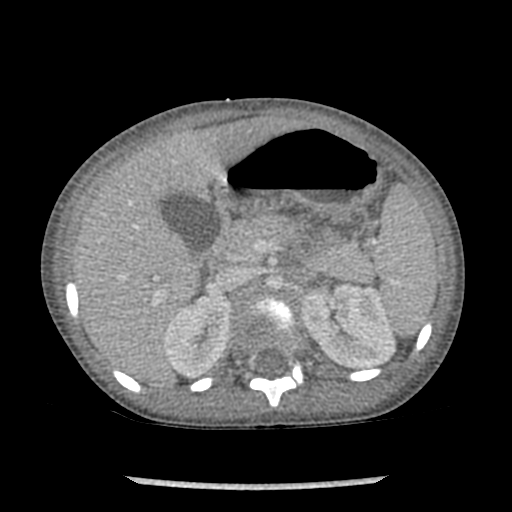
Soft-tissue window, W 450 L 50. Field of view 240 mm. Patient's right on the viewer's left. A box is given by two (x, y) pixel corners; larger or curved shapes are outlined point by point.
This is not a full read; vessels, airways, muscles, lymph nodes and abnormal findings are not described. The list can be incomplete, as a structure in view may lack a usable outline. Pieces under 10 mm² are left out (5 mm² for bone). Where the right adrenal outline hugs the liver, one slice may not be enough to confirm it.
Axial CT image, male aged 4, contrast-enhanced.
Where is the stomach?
Outline (306, 126) (324, 128) (355, 140) (381, 164) (383, 175) (379, 187) (355, 220) (336, 223) (308, 204) (293, 199) (262, 211) (230, 209) (217, 201) (214, 183) (230, 162) (281, 132).
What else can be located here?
Liver: outline (270, 117) (309, 121) (276, 131) (233, 154) (215, 168) (205, 193) (173, 187) (157, 197) (154, 205) (157, 219) (179, 241) (182, 252) (195, 265) (196, 283) (188, 298) (169, 316) (161, 335) (163, 360) (175, 377) (172, 385) (159, 385) (125, 373) (111, 361) (90, 332) (78, 293) (76, 257) (92, 202) (119, 170) (158, 144) (217, 126)
Gallbladder: outline (175, 191) (204, 196) (214, 202) (222, 212) (219, 235) (214, 245) (198, 261) (190, 257) (184, 248) (183, 241) (163, 224) (158, 214) (157, 208) (160, 198)
Right kidney: outline (204, 297) (224, 297) (228, 300) (229, 330) (223, 350) (215, 362) (200, 375) (187, 377) (178, 373) (166, 358) (166, 333) (178, 312) (193, 301)
Duodenum: outline (227, 213) (233, 214) (236, 218) (235, 228) (221, 251) (212, 277) (201, 286) (201, 264) (218, 243) (224, 229) (225, 215)
Pancreas: outline (277, 214) (293, 217) (300, 223) (302, 234) (299, 241) (294, 244) (287, 244) (266, 237) (256, 236) (251, 241) (251, 245) (261, 256) (261, 261) (226, 262) (223, 260) (224, 252) (232, 241) (241, 221); (301, 242)-(373, 282)
Spinal canal: (255, 348)-(288, 378)
Left kidney: outline (339, 285) (360, 285) (380, 293) (395, 343) (393, 354) (386, 360) (364, 368) (347, 367) (331, 358) (307, 328) (301, 312) (304, 296) (318, 288)
Spleen: outline (393, 184) (405, 187) (421, 205) (429, 224) (437, 265) (437, 286) (429, 315) (408, 335) (401, 335) (390, 320) (381, 276) (381, 230)
Bones: (66, 283)-(78, 316); (114, 371)-(140, 392); (191, 378)-(211, 391); outline (296, 365) (300, 367) (302, 375) (301, 382) (297, 382) (294, 388) (290, 388) (282, 392) (279, 397) (277, 405) (275, 406) (270, 404) (266, 394) (263, 391) (253, 389) (250, 387) (249, 384) (254, 378) (275, 380) (285, 376) (292, 377) (292, 370); (258, 299)-(291, 322); (350, 369)-(379, 381); (416, 324)-(431, 349)
Skin surface: outline (234, 98) (306, 100) (354, 115) (407, 148) (430, 171) (449, 201) (463, 249) (464, 291) (459, 322) (449, 349) (433, 375) (410, 399) (385, 415) (360, 423) (322, 427) (192, 429) (157, 424) (125, 409) (94, 383) (68, 348) (50, 315) (42, 288) (42, 243) (52, 209) (76, 170) (108, 140) (146, 118) (189, 103)